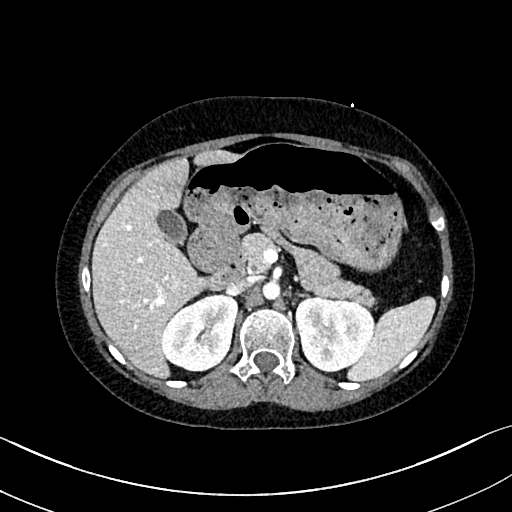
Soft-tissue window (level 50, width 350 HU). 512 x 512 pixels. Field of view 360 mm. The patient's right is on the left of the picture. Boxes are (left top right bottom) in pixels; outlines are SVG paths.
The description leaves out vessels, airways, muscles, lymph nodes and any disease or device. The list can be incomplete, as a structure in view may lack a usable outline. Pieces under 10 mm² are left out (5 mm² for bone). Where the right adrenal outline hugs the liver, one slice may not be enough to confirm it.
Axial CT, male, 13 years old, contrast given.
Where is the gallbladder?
At (155 207 186 245).
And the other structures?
- Liver: outline M181 158L187 160L188 172L179 203L175 207L163 205L156 210L153 226L170 246L181 252L198 277H210L209 287L179 307L161 331L160 350L169 374L160 378L132 363L100 323L93 291V253L103 225L131 187L154 168Z; (193 150 239 165)
- Right kidney: outline M217 295L227 296L237 304L227 352L206 370L193 371L175 365L166 358L162 350V335L167 324L183 308Z
- Stomach: outline M273 142L356 154L393 184L403 204L404 219L397 252L387 267L370 271L340 263L312 244L291 240L273 224L253 221L247 230L239 232L201 225L185 215L183 199L186 185L198 168L233 162L247 150Z
- Duodenum: outline M200 226L234 232L245 253V275L228 283L222 289L212 290L210 287L212 274L196 268L188 257L186 242L195 229Z
- Pancreas: (240 232 276 274); outline M340 278L351 281L367 289L374 298L373 306L369 307L359 301L344 297H323L315 292V288L319 284H328Z
- Spinal canal: (254 352 278 371)
- Small intestine: outline M261 225L273 226L278 230L280 235L290 243L300 248L317 252L331 260L339 266L341 271L340 274L329 282H319L312 291L304 289L298 277L294 256L265 234L260 228Z
- Left kidney: outline M315 297L359 304L367 310L373 320V332L369 343L362 354L346 367L334 371L323 370L316 367L304 354L296 322V309L302 301Z
- Spleen: outline M424 296L431 297L435 306L431 319L416 345L395 366L384 373L363 381L349 379L347 376L349 369L366 351L382 315Z
- Skeleton: (82 269 89 290); (109 346 124 363); (167 381 185 387); outline M262 310L281 314L291 325L293 334L291 362L294 369L292 377L287 382L274 371L280 362L279 358L268 350L258 351L253 357V362L259 370L257 373H251L243 380L231 371L243 355L240 331L244 322L249 316Z; (339 382 359 389); (400 351 416 367); (432 218 443 229); (442 276 448 295)
- Outer skin contour: outline M221 96L317 98L368 112L410 139L451 189L465 216L473 246L475 276L471 306L463 334L450 361L431 384L412 398L373 417L340 425L305 429L196 427L158 419L126 404L99 383L72 351L58 314L56 260L62 232L74 204L106 161L145 124L179 106Z